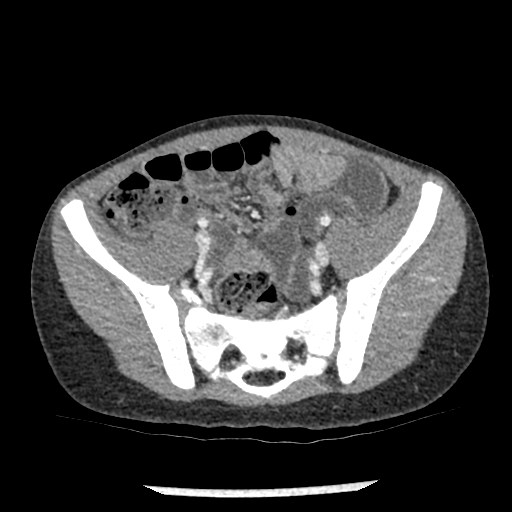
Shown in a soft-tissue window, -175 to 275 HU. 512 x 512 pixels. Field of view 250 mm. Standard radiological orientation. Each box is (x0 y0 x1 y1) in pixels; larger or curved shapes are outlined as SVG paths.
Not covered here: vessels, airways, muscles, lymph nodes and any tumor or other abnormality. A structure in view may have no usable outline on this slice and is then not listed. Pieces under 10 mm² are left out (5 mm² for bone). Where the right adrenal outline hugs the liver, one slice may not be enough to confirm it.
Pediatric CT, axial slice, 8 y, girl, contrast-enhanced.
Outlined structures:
- Small intestine: outline M263 129L307 146L373 160L387 179V200L375 213L351 212L338 217L323 213L318 218L323 235L315 244L308 264L307 283L311 301L307 304L293 303L284 297L270 261L255 246L245 248L239 264L213 282L210 268L205 265L212 248L208 218L198 214L194 225L179 219L180 190L140 168L144 161L158 154L206 150Z with a hole M239 171L248 179L252 193L250 201H259L264 206L266 218L262 222L253 224L247 217L236 216L227 208V199L242 192L238 186L232 190L228 185L229 178Z with a hole M274 171L285 189L283 193L272 189L264 180Z with a hole M200 198L218 207L226 219L222 221L211 210H204L198 204Z with a hole M233 225L251 229L258 225L263 229L256 239H247L233 232L230 228Z
- Large intestine: outline M136 170L156 183L171 185L177 189V200L171 218L159 225L153 236L148 239H133L122 235L109 223L101 208L102 200L107 193L125 176Z; outline M248 249L257 250L264 256L277 287L278 300L276 302H251L246 306L244 315L240 317L222 314L217 309L214 300V284L222 276L239 267L243 253Z
- Rectum: (246 303 274 318)
- Skeleton: outline M74 199L82 202L97 238L120 265L142 281L169 286L168 293L178 309L179 327L193 375L194 385L191 388L178 387L171 381L141 307L131 290L92 258L71 234L61 209Z; outline M182 289L196 295L201 306L211 313L251 321L287 319L332 295L338 312L334 348L319 374L305 375L269 397L247 392L224 376L214 379L197 362L184 329L189 310L197 304L185 299Z with a hole M287 336L296 339L302 336L305 340L309 353L304 365L292 364L279 356Z with a hole M229 343L240 349L246 362L224 373L219 371L217 363Z with a hole M272 366L283 370L286 375L271 386H251L241 378L248 369Z; outline M428 181L442 188L434 222L419 247L386 282L376 308L360 370L349 383H344L338 372L337 353L340 347L339 324L347 300V284L373 269L397 245L413 219L422 185Z
- Outer skin contour: outline M225 115H281L320 122L434 168L461 193L477 221L485 248L490 277L487 320L473 359L455 383L433 403L400 417L331 430L200 428L104 415L78 403L61 386L42 349L31 303L34 251L51 204L65 186L82 174L170 130Z